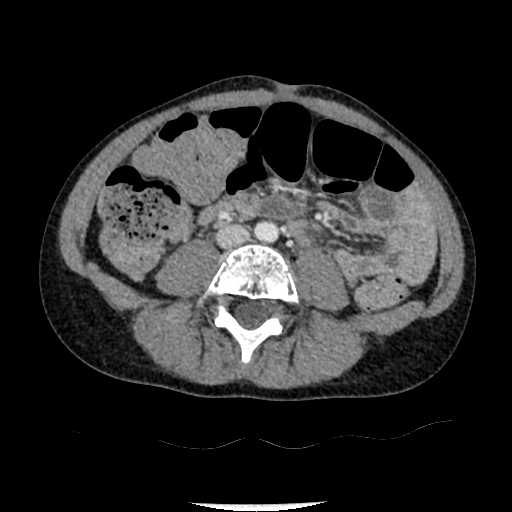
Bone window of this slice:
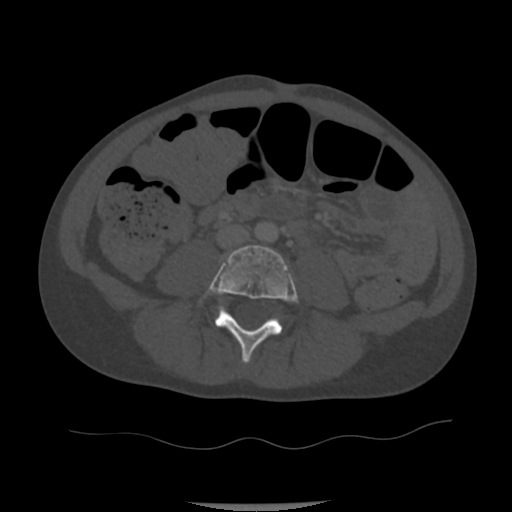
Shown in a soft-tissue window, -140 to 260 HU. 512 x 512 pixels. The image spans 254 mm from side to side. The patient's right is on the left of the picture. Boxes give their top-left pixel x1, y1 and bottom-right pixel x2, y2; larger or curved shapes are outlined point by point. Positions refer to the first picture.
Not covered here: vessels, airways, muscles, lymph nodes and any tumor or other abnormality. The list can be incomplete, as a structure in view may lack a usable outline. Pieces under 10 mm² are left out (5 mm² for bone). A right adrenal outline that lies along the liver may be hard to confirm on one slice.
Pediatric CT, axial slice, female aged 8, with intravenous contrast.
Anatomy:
Small intestine: outline [252, 134, 268, 171, 265, 187, 273, 192, 304, 195, 307, 213, 323, 234, 317, 243, 305, 248, 298, 246, 286, 222, 264, 216, 241, 222, 228, 211, 221, 210, 214, 220, 203, 225, 198, 224, 199, 212, 226, 190, 226, 175, 247, 160, 247, 143]; outline [387, 142, 405, 158, 427, 196, 437, 227, 437, 255, 427, 278, 414, 288, 392, 271, 362, 277, 351, 288, 334, 258, 334, 251, 343, 248, 354, 254, 375, 255, 384, 249, 384, 241, 378, 236, 347, 232, 329, 212, 318, 209, 314, 204, 322, 199, 357, 218, 364, 216, 353, 194, 326, 194, 319, 190, 318, 181, 330, 178, 368, 182]
Large intestine: outline [281, 100, 295, 100, 306, 106, 314, 123, 324, 117, 331, 118, 380, 137, 384, 144, 371, 177, 367, 181, 329, 177, 319, 173, 310, 160, 299, 183, 284, 183, 267, 167, 254, 128, 246, 141, 245, 160, 225, 174, 225, 187, 221, 194, 206, 205, 190, 206, 195, 215, 193, 236, 170, 247, 144, 280, 131, 280, 106, 259, 97, 244, 102, 223, 95, 206, 107, 175, 127, 154, 141, 144, 148, 144, 158, 127, 179, 113, 242, 106, 261, 106, 263, 111, 270, 103]; x1=353 y1=273 x2=411 y2=313
Skeleton: outline [248, 245, 267, 247, 281, 256, 289, 266, 297, 301, 278, 297, 251, 298, 238, 293, 218, 293, 208, 290, 222, 262, 234, 250]; outline [220, 306, 222, 306, 237, 323, 246, 330, 254, 330, 271, 318, 277, 318, 282, 329, 280, 333, 270, 334, 262, 340, 253, 349, 249, 361, 244, 362, 242, 361, 242, 349, 239, 342, 226, 327, 219, 327, 214, 322, 218, 315]
Outer skin contour: outline [234, 76, 259, 76, 287, 84, 320, 85, 359, 100, 421, 150, 451, 186, 471, 231, 475, 286, 459, 342, 444, 365, 426, 381, 406, 391, 378, 397, 294, 401, 202, 397, 106, 375, 75, 356, 54, 331, 42, 303, 39, 257, 48, 216, 70, 173, 99, 141, 128, 120, 196, 88]